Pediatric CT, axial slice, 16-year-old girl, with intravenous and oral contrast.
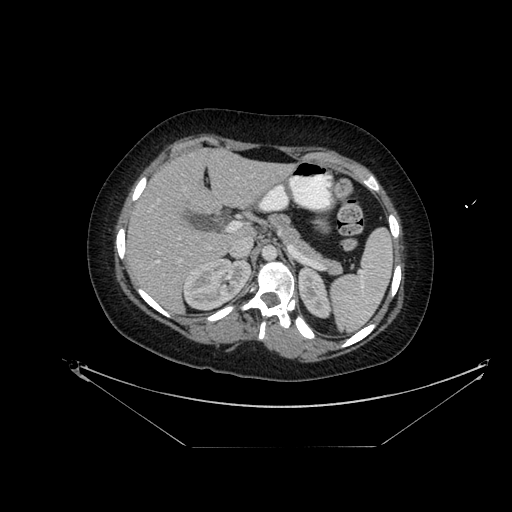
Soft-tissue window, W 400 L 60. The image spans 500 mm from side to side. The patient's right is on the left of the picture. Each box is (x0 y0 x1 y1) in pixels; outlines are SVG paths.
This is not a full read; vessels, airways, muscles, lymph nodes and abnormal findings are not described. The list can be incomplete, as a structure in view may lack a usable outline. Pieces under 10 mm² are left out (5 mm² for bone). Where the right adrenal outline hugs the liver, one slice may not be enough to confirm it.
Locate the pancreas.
Outline M274 213L284 214L288 216L292 226L295 228L301 238L318 253L328 259L338 262L341 266L342 272L336 275H331L328 273L322 263L303 255L292 244L284 243L281 238L282 232L279 229L275 230L270 223L269 216Z; about 11.3 cm² on this slice.
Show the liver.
Outline M208 147L228 150L255 161L294 163L295 166L251 209L224 205L215 213L185 212V219L197 230L221 232L232 220L239 219L251 221L256 234L236 239L224 255L200 263L186 273L181 287L185 313L179 314L155 300L132 274L126 257L127 229L132 212L150 179L171 160Z; about 132.6 cm² on this slice.
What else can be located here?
Right kidney: outline M222 258L231 262L245 260L251 269L246 282L232 298L217 307L207 310L192 307L184 297L183 290L186 277L198 266Z; about 24.3 cm² on this slice
Gallbladder: (185 208 231 231); about 6.7 cm² on this slice
Stomach: outline M302 160L323 164L332 172L334 180L332 192L337 203L329 214L328 222L331 230L327 234L315 229L313 225L315 213L312 210L300 207L291 199L285 207L276 211L265 212L260 209L259 204L262 198L275 186L286 180Z; about 28.8 cm² on this slice
Spinal canal: (262 293 279 306)
Left adrenal gland: outline M283 247L291 257L305 265L293 259L292 261L294 263V267L289 260Z
Left kidney: (298 268 330 317); about 10.8 cm² on this slice
Spleen: outline M379 227H384L389 232L392 244V268L387 287L373 313L361 326L350 332L340 330L336 325L330 286L341 276L360 270L366 241Z; about 36.4 cm² on this slice
Large intestine: (334 177 364 251); about 14.4 cm² on this slice
Skeleton: (116 229 125 257); outline M143 178L145 179V186L139 196L136 199H133L132 196L134 190L140 180Z; outline M141 289L153 299L168 315H164L152 307L141 296L139 292V290Z; outline M226 307H230L231 310L225 316L217 320L208 319L211 315Z; outline M270 262L281 263L287 268L293 277V293L290 300L294 301V306L292 309L286 311L289 318V325L287 327L280 324V320L276 315H263L261 310L255 307H249L246 309L242 308L255 296L259 289L258 276L260 270Z with a hole M265 292H271L278 298L277 302L269 308L260 298V296Z; (259 323 265 338); outline M298 318H301L312 331L313 337L306 338L299 332L295 323V321Z; outline M372 324L373 328L363 338L349 345H344L354 334Z; outline M371 176L377 185V189L371 188L364 182Z; (389 215 399 236); (392 266 401 295)
Outer skin contour: outline M198 108L329 116L364 129L393 155L421 199L433 243V279L427 307L417 331L399 354L379 365L325 379L265 381L170 361L127 339L111 324L92 286L86 255L88 224L96 197L114 167L147 132L171 116Z